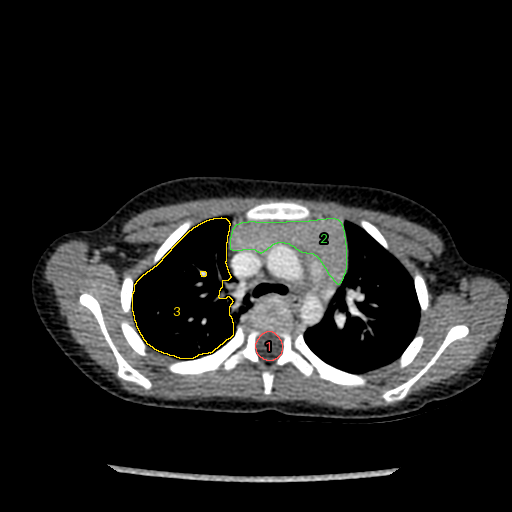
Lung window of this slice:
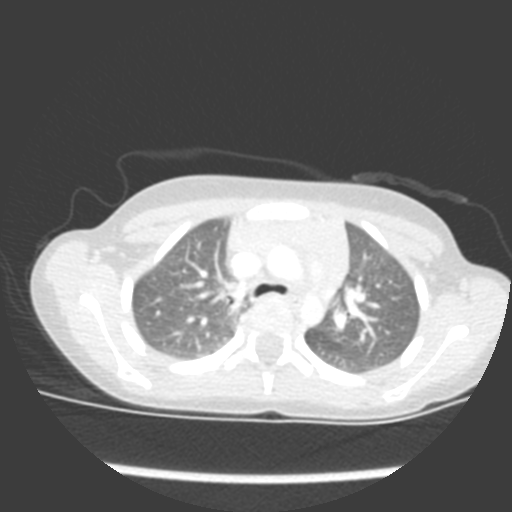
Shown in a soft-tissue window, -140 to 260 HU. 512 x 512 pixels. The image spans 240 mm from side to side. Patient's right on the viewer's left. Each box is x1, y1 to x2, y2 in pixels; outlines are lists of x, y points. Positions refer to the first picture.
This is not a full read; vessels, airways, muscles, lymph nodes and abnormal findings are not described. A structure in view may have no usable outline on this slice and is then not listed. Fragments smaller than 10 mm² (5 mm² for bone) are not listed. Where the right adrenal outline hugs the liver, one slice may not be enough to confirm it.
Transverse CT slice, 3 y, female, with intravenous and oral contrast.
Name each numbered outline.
1: vertebral canal
2: thymus
3: right lung
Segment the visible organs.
| Structure | Location |
|---|---|
| Right lung | outline [221, 217, 230, 223, 225, 262, 231, 277, 222, 281, 218, 296, 229, 296, 233, 301, 229, 307, 233, 335, 212, 352, 193, 358, 179, 358, 158, 351, 146, 343, 136, 326, 132, 311, 134, 284, 189, 230, 206, 220] |
| Thymus | outline [326, 218, 338, 219, 344, 230, 346, 269, 339, 284, 328, 274, 315, 255, 301, 252, 288, 243, 275, 243, 261, 253, 254, 249, 230, 249, 232, 229, 241, 222, 308, 221] |
| Vertebral canal | x1=255 y1=331 x2=282 y2=360 |
| Esophagus | x1=279 y1=292 x2=302 y2=308 |
| Left lung | outline [348, 222, 366, 232, 399, 262, 413, 282, 419, 304, 417, 328, 401, 354, 384, 365, 362, 372, 351, 372, 326, 362, 304, 339, 305, 332, 318, 324, 333, 306, 332, 317, 339, 330, 349, 318, 359, 318, 365, 323, 370, 319, 359, 307, 366, 295, 358, 285, 344, 288, 344, 307, 337, 305, 335, 298, 349, 268, 345, 226] |
| Bone | outline [84, 293, 90, 295, 97, 301, 100, 307, 105, 328, 113, 345, 123, 359, 150, 383, 150, 386, 148, 388, 135, 381, 124, 379, 118, 375, 118, 362, 101, 330, 96, 317, 87, 307, 80, 303, 80, 296]; x1=120 y1=279 x2=132 y2=311; x1=122 y1=324 x2=143 y2=355; outline [184, 224, 187, 224, 188, 226, 185, 232, 156, 260, 154, 258, 164, 242, 172, 233]; outline [239, 328, 241, 328, 242, 330, 243, 340, 241, 344, 230, 354, 231, 356, 236, 355, 237, 360, 235, 364, 229, 369, 225, 368, 225, 359, 215, 369, 204, 371, 200, 374, 181, 374, 175, 372, 172, 369, 174, 365, 180, 362, 196, 360, 215, 353, 235, 336]; x1=242 y1=332 x2=257 y2=361; x1=248 y1=203 x2=308 y2=219; x1=263 y1=373 x2=272 y2=393; outline [286, 335, 290, 338, 291, 350, 299, 355, 309, 365, 312, 364, 311, 362, 295, 345, 296, 339, 299, 335, 301, 335, 304, 343, 311, 352, 324, 363, 333, 368, 356, 376, 361, 380, 361, 383, 355, 385, 338, 384, 321, 377, 314, 366, 312, 367, 311, 373, 306, 375, 292, 360, 281, 364, 278, 363, 278, 359, 283, 353, 285, 339, 284, 336]; x1=362 y1=222 x2=386 y2=246; outline [457, 325, 464, 325, 468, 329, 467, 334, 449, 343, 435, 361, 409, 387, 403, 397, 388, 401, 384, 397, 384, 394, 404, 384, 418, 374, 436, 354, 446, 338, 448, 332, 454, 326]; x1=402 y1=337 x2=422 y2=365; x1=415 y1=277 x2=428 y2=309 |
| Body surface (skin) | outline [193, 176, 369, 186, 394, 192, 428, 209, 442, 222, 469, 261, 495, 272, 510, 284, 510, 302, 491, 354, 478, 378, 468, 388, 449, 398, 402, 415, 372, 419, 168, 409, 132, 403, 99, 387, 65, 355, 40, 319, 32, 293, 36, 265, 44, 251, 58, 238, 97, 226, 148, 188] |